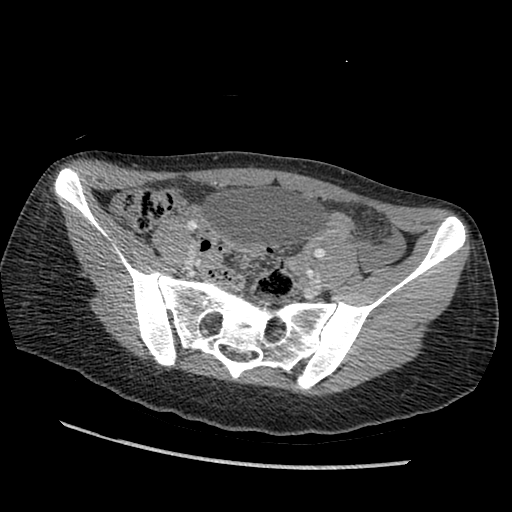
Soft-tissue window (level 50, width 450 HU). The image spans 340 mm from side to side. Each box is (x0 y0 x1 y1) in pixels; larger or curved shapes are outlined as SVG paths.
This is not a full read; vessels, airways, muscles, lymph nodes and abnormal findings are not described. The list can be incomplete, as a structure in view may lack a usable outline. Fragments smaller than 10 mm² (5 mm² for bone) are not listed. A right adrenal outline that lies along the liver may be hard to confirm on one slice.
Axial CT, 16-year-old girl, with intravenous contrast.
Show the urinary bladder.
Outline M260 186H278L315 200L326 211L323 226L301 243L282 245L237 241L213 224L205 210L206 199L211 194Z.
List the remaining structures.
- Large intestine: (109 187 175 234); (249 256 295 302)
- Small intestine: outline M176 191L189 202L199 205L210 224L225 237L239 244L278 246L281 251L268 257L244 252L225 254L222 258L224 262L247 281L245 288L241 291L220 287L204 280L195 267L198 227L193 219L176 209Z; (312 212 353 245)
- Bones: outline M66 168L70 169L77 174L87 206L97 224L106 235H104L73 204L61 197L56 192V179L60 172Z; outline M451 216L464 227L463 244L374 307L344 358L331 373L308 388L301 387L298 379L312 353L299 359L288 370L279 365H257L245 369L235 378L213 354L190 345L183 346L169 308L166 315L175 357L170 365L160 363L140 334L133 280L116 249L131 267L143 274L158 272L175 280L209 283L267 312H277L293 303L336 305L343 302L359 307L373 303L413 272L426 256L439 227Z with a hole M209 312L220 313L223 318L220 332L215 336H208L200 328V320Z with a hole M275 317L285 323L286 330L284 337L273 343L263 334L267 323Z with a hole M221 343L241 351L252 349L259 355L250 362H236L219 351Z
- Skin surface: outline M88 150L142 156L237 151L303 158L332 164L387 186L438 198L460 207L471 217L481 235L497 299V335L479 379L466 394L431 413L340 435L277 437L225 431L171 413L147 409L73 371L24 351L14 338L1 296V252L24 203L43 173L56 161Z